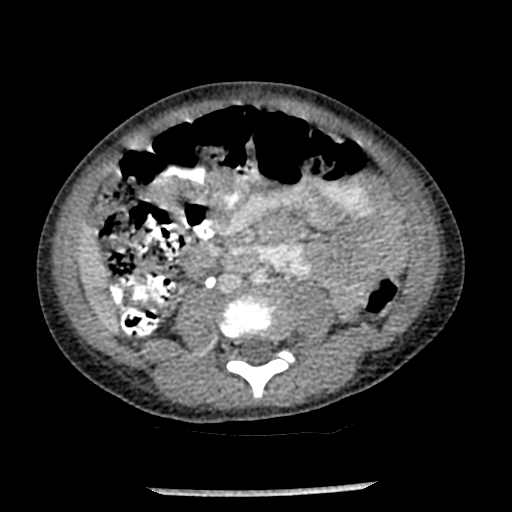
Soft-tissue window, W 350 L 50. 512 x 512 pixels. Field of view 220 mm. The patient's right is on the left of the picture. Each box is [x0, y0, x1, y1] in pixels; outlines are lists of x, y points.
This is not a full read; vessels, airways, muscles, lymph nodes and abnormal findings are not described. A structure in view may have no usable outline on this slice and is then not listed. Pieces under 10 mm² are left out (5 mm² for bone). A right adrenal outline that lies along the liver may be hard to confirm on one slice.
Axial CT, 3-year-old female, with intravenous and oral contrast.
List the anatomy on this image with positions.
- Liver: outline 84,223 94,240 101,260 117,321 117,334 110,331 97,317 84,290 78,264 78,243
- Duodenum: [226, 244, 312, 279]
- Small intestine: outline 205,164 243,180 285,187 298,187 305,179 335,183 366,171 378,174 390,184 403,213 408,243 404,271 400,275 392,271 376,274 366,286 354,316 346,322 339,318 329,292 316,276 312,254 301,242 235,241 201,280 191,281 183,270 182,261 197,244 196,235 170,203 145,191 171,166 192,171
- Large intestine: outline 238,102 276,108 348,136 366,150 370,161 362,171 345,179 304,177 297,185 248,179 206,161 192,169 168,166 143,190 143,194 170,205 194,243 179,263 175,312 152,334 131,339 120,327 105,265 87,216 90,205 127,149 172,123; [361, 274, 401, 320]
- Skeleton: [221, 300, 270, 337]; outline 283,351 290,353 293,358 293,361 289,361 287,363 288,366 284,370 273,374 268,379 263,386 262,393 259,397 254,396 252,386 244,377 238,373 230,371 227,368 227,364 231,361 243,361 253,367 263,366 272,360 280,359 281,358 279,354
- Outer skin contour: outline 229,81 279,82 315,90 355,109 400,141 426,168 451,208 463,246 464,278 456,307 440,333 421,352 375,385 298,415 254,422 193,424 157,417 129,405 93,383 67,359 53,339 42,314 36,279 37,250 44,221 58,191 100,140 126,119 166,96 195,86